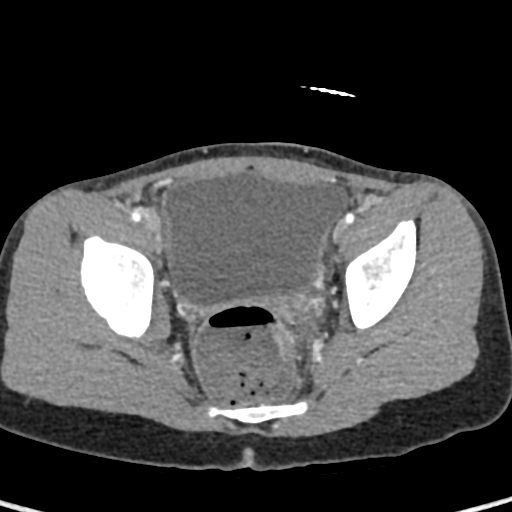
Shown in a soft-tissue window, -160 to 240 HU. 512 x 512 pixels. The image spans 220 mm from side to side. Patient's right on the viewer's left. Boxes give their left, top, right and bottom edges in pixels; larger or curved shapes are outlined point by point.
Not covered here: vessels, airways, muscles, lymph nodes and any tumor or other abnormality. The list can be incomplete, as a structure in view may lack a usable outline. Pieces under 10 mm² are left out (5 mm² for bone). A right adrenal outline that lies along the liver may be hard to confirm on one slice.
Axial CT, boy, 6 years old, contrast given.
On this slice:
| Organ or tissue | Where |
|---|---|
| Bladder | outline (238, 170) (337, 186) (346, 192) (347, 201) (329, 228) (320, 255) (317, 279) (304, 296) (250, 299) (206, 309) (186, 307) (176, 294) (166, 254) (162, 209) (164, 191) (169, 185) (182, 180) |
| Rectum | outline (248, 302) (268, 307) (285, 326) (293, 347) (294, 377) (288, 393) (280, 399) (222, 407) (209, 398) (200, 382) (192, 360) (192, 342) (211, 313) |
| Bone | outline (94, 236) (135, 250) (150, 263) (153, 274) (150, 319) (139, 336) (127, 336) (113, 330) (87, 298) (81, 281) (81, 265) (84, 242); outline (300, 402) (304, 402) (306, 405) (306, 408) (302, 413) (279, 417) (271, 417) (256, 422) (242, 421) (236, 417) (229, 417) (222, 413) (217, 413) (212, 416) (209, 414) (212, 408) (218, 410) (235, 410) (252, 407) (256, 408) (263, 405) (294, 405); outline (409, 220) (415, 227) (415, 260) (410, 278) (397, 301) (383, 317) (370, 326) (359, 328) (354, 323) (349, 308) (345, 277) (347, 267) (358, 256) (384, 240) (400, 222) |
| Body surface (skin) | outline (232, 142) (287, 142) (314, 146) (374, 166) (428, 175) (458, 191) (474, 207) (489, 232) (510, 302) (510, 309) (507, 309) (511, 327) (510, 410) (484, 427) (402, 455) (279, 471) (206, 471) (140, 465) (77, 453) (1, 431) (1, 238) (28, 207) (56, 188) (181, 150) |